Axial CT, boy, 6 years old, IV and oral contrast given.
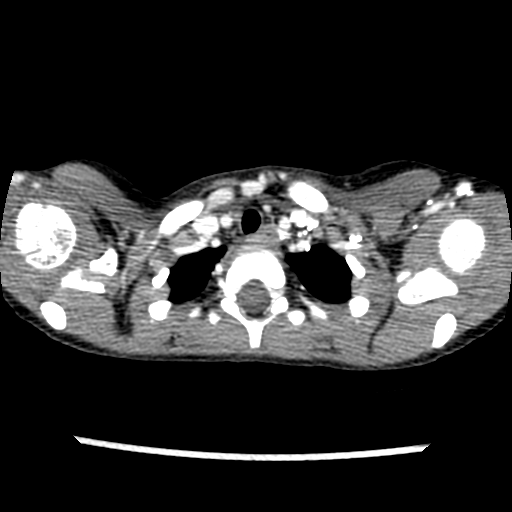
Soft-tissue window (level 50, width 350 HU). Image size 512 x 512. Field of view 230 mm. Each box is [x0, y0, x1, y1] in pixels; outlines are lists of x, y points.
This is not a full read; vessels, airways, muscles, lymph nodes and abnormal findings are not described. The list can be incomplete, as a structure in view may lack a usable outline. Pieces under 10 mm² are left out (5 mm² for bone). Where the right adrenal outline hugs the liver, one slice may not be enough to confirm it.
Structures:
| Organ or tissue | Where |
|---|---|
| Right lung | outline 220,247 224,248 224,252 214,264 204,288 191,299 179,302 172,301 170,299 171,288 168,278 171,269 178,260 183,256 206,248 |
| Spinal canal | [239, 283, 267, 313] |
| Esophagus | [255, 228, 276, 243] |
| Left lung | outline 316,244 324,244 342,257 351,273 350,294 342,302 327,302 312,295 286,260 289,254 307,252 |
| Bones | outline 30,203 40,204 43,208 48,206 60,208 67,214 75,228 75,240 71,251 58,265 50,268 36,267 26,261 26,257 38,252 40,248 22,253 16,245 19,238 16,235 17,219 21,210; [40, 301, 66, 329]; outline 77,269 81,270 80,277 83,280 84,279 89,282 100,282 103,285 104,291 92,292 72,287 63,287 61,285 62,278 66,276 69,272; [89, 248, 116, 275]; [148, 300, 170, 320]; [152, 267, 169, 288]; outline 191,201 199,201 203,205 201,211 195,218 180,225 171,233 168,234 160,232 160,225 167,214 178,206; [190, 308, 198, 316]; [211, 316, 217, 322]; outline 262,250 270,252 281,266 284,283 280,288 272,287 271,289 285,298 287,308 285,311 277,313 263,326 259,345 252,347 246,327 223,309 221,301 226,296 219,282 220,280 226,281 228,270 237,257 with a hole 252,277 260,279 273,298 270,308 273,314 261,322 246,320 234,302 234,294 243,283; [288, 311, 304, 325]; [290, 182, 327, 212]; [310, 305, 325, 318]; [346, 254, 365, 278]; [349, 296, 368, 317]; [398, 268, 457, 304]; [399, 273, 406, 279]; [432, 313, 456, 347]; [439, 219, 485, 273] |
| Skin surface | outline 70,160 105,164 155,194 169,192 211,174 267,165 343,173 389,161 410,160 476,176 493,184 510,207 510,303 489,331 464,347 430,363 397,370 350,371 253,362 136,361 80,351 52,339 21,318 1,297 0,282 1,207 13,180 27,170 |